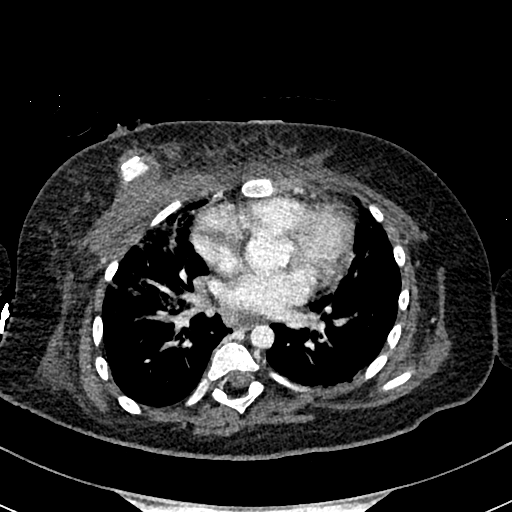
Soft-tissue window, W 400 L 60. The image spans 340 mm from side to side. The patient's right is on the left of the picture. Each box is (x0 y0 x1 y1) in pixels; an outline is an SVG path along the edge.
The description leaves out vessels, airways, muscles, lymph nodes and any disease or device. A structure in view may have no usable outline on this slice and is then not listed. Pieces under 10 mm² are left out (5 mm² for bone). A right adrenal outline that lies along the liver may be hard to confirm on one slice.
CT, axial slice, boy, 13 years old, contrast given.
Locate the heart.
Outline M266 198H286L335 208L345 212L353 224L351 255L339 279L306 305L280 315L247 311L220 302L212 292L210 268L191 238L194 222L203 211Z; 65.5 cm².
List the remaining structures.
- Spinal canal: (232 375 247 387)
- Right lung: outline M179 230L188 231L185 239L207 271L192 277L182 267L177 272L183 285L179 292L165 282L142 278L165 295L160 297L163 308L144 317L173 326V335L162 343L157 352L174 347L189 349L192 346L190 339L184 334L177 336L198 315L207 318L217 315L228 331L211 350L199 380L183 398L165 405H148L127 395L114 380L104 342L102 306L106 290L117 286L114 276L120 263L133 247L143 249L147 246L151 242L148 238L150 232L155 236L165 232L167 243L164 248L172 251L178 245Z; 56.0 cm²
- Left lung: outline M362 212H368L383 228L399 269L401 287L395 320L377 355L350 379L325 386L298 383L275 370L266 359L275 337L272 325L277 323L295 330L324 331L326 323L310 305L333 293L347 274L355 256V229Z with a hole M338 318H345L346 322L336 326L333 321Z with a hole M308 339L314 343L312 349L304 345Z; 50.3 cm²
- Esophagus: (236 312 255 330); 1.4 cm²
- Bones: (92 317 102 344); (95 357 107 379); (105 261 117 280); (118 396 139 413); outline M176 201L179 202V206L163 219L152 225V221L156 216Z; (188 380 206 404); outline M228 343H235L243 346L258 367L257 369H247L244 371L237 368L230 369L217 378L210 379L208 377V373L212 367L213 358L216 352Z; outline M252 382H259L262 386V389L253 400L244 408V410L241 413L234 407H231L218 401L212 395L214 390L217 388L220 389L229 400L243 398L248 394V390Z; (242 179 273 197); outline M272 374L280 376L296 389L279 382L272 376Z; outline M381 355H384L386 357L385 363L375 374L367 378V369L371 363Z; (370 206 383 220); (384 372 410 389); (388 324 400 348); (394 246 405 265); (398 290 409 309)
- Skin surface: outline M138 120H278L322 124L364 132L405 149L429 167L459 201L477 231L491 270L499 274L510 269L511 366L497 365L466 402L433 414L403 435L351 449L255 461L189 459L131 449L72 431L2 401L0 310L3 303L14 295L16 252L4 253L1 247L12 250L16 246L32 203L61 165L114 128Z